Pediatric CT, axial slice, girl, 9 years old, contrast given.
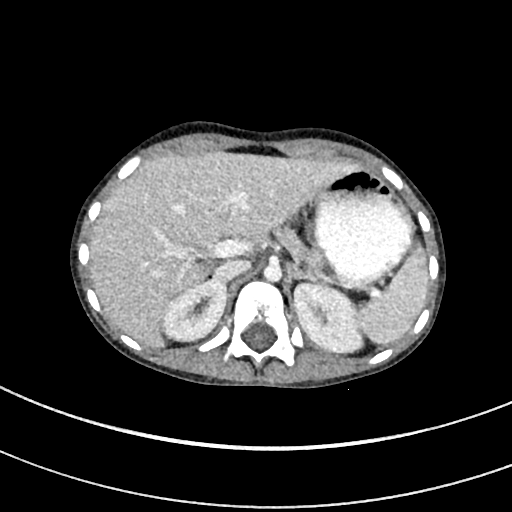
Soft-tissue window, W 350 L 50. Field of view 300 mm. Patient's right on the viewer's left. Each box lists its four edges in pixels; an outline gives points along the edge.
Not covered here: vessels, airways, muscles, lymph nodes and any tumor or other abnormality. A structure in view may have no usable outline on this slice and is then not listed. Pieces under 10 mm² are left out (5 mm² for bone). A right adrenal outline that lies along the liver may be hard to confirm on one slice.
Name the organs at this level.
Liver, right kidney, vertebral canal, pancreas, left adrenal, left kidney, stomach and spleen.
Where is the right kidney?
Outline (213, 279) (224, 282) (226, 287) (225, 307) (216, 325) (203, 337) (196, 340) (181, 342) (168, 337) (160, 323) (162, 312) (166, 306) (182, 292).
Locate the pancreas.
Outline (281, 228) (288, 228) (293, 230) (300, 241) (320, 259) (325, 268) (325, 271) (323, 272) (320, 270) (306, 267) (296, 260) (290, 253) (288, 248) (276, 235) (277, 230).
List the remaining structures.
Liver: outline (209, 152) (357, 163) (363, 167) (345, 171) (324, 185) (310, 201) (271, 229) (254, 255) (219, 259) (201, 281) (173, 295) (158, 315) (159, 331) (165, 346) (163, 349) (153, 348) (117, 327) (100, 305) (89, 265) (94, 225) (113, 189) (144, 163) (160, 156)
Vertebral canal: outline (255, 322) (262, 322) (268, 324) (275, 331) (275, 340) (273, 344) (267, 349) (253, 349) (243, 339) (242, 333) (245, 327)
Left adrenal: outline (286, 260) (293, 261) (309, 274) (328, 283) (316, 282) (303, 278) (290, 282) (285, 266)
Left kidney: outline (303, 282) (333, 288) (352, 301) (364, 343) (362, 348) (350, 353) (330, 352) (321, 348) (308, 336) (298, 317) (293, 298) (295, 287)
Stomach: outline (360, 169) (374, 173) (389, 185) (405, 204) (416, 227) (415, 239) (404, 259) (381, 281) (366, 287) (351, 285) (328, 268) (311, 230) (313, 208) (319, 194) (341, 176)
Spleen: outline (418, 242) (425, 250) (427, 262) (428, 283) (425, 301) (418, 316) (402, 336) (388, 344) (378, 346) (363, 332) (359, 324) (359, 309) (364, 302) (379, 294) (388, 285)
Bone: left=79, top=244, right=88, bottom=264; left=87, top=290, right=99, bottom=310; left=88, top=202, right=100, bottom=220; left=118, top=158, right=139, bottom=178; left=121, top=335, right=140, bottom=349; outline (224, 327) (227, 328) (229, 334) (222, 343) (206, 351) (200, 350) (199, 348) (203, 344) (214, 338); outline (252, 282) (269, 284) (279, 292) (283, 315) (287, 323) (288, 337) (290, 339) (292, 337) (296, 327) (300, 331) (302, 339) (300, 346) (291, 340) (289, 341) (293, 348) (293, 363) (291, 365) (279, 357) (271, 355) (265, 355) (259, 361) (249, 354) (235, 356) (230, 353) (225, 358) (232, 342) (238, 297) (242, 289) with a hole (252, 320) (267, 322) (275, 329) (278, 336) (274, 344) (260, 354) (251, 350) (239, 336) (240, 332); left=370, top=349, right=391, bottom=363; left=382, top=167, right=402, bottom=188; left=414, top=310, right=428, bottom=332; left=418, top=212, right=429, bottom=231; left=429, top=256, right=438, bottom=278
Body surface (skin): outline (191, 121) (216, 122) (249, 130) (299, 127) (338, 130) (372, 145) (401, 169) (432, 208) (445, 254) (445, 281) (435, 320) (423, 340) (407, 356) (376, 373) (324, 387) (209, 385) (146, 367) (121, 353) (98, 331) (80, 302) (70, 267) (72, 234) (80, 209) (98, 182) (135, 146) (165, 128)